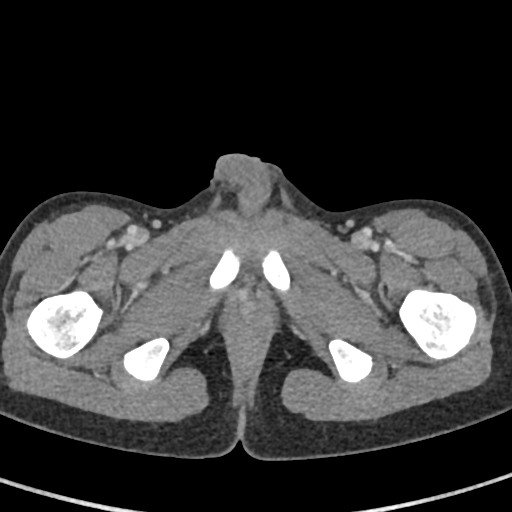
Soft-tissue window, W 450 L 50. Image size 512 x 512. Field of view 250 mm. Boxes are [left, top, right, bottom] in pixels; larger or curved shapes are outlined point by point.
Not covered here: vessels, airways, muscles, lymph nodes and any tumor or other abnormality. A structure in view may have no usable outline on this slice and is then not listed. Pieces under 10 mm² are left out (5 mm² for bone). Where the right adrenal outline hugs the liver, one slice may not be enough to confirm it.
Axial CT, boy, 9 years old, contrast given.
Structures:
The rectum is at [240, 330, 252, 346]. Prostate: [239, 300, 260, 324]; 1.0 cm². Right proximal femur: outline 75,291 87,292 104,311 97,331 92,339 71,357 59,358 49,355 29,335 26,329 28,317 43,299; 9.0 cm². The left proximal femur is at outline 415,289 450,293 473,307 476,315 473,331 466,344 454,355 445,359 430,357 404,326 399,308 407,294; 9.5 cm². Other bones at [124, 337, 168, 381]; [210, 249, 239, 289]; [262, 250, 289, 290]; [329, 339, 372, 382]. Skin surface: outline 233,154 252,156 275,166 306,195 327,208 344,210 392,200 432,200 447,204 472,220 510,276 510,412 398,447 294,461 264,460 241,451 205,459 141,455 67,439 1,417 0,252 1,245 22,220 42,202 68,192 102,192 155,206 172,206 199,191 219,161.